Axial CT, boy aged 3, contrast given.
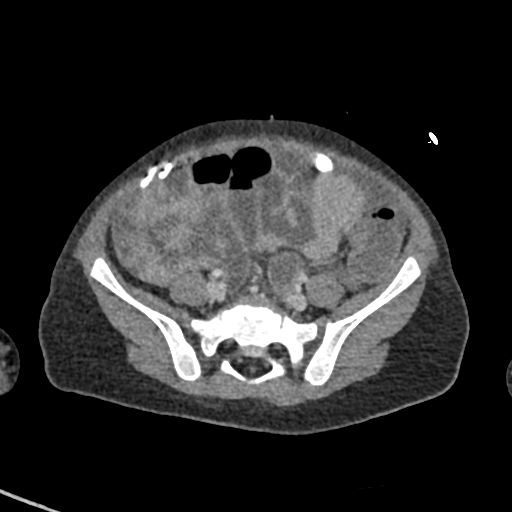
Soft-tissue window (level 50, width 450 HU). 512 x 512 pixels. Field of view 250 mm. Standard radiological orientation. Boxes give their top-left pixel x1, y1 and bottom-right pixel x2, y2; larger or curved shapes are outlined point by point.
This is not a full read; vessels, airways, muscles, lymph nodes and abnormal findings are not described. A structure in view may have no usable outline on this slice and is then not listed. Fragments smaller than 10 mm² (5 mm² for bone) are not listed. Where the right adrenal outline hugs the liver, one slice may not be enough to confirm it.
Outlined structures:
The small intestine is at outline [253, 141, 310, 148, 363, 170, 399, 199, 405, 210, 405, 222, 393, 206, 381, 203, 362, 211, 350, 223, 333, 257, 314, 260, 292, 247, 276, 246, 270, 250, 258, 250, 251, 258, 248, 271, 238, 276, 221, 267, 199, 268, 182, 273, 166, 286, 159, 286, 123, 266, 114, 250, 110, 220, 116, 202, 130, 186, 152, 170, 182, 156, 215, 146] with a hole [244, 143, 261, 144, 272, 151, 276, 166, 267, 177, 257, 181, 231, 178, 222, 187, 194, 187, 189, 183, 188, 165, 196, 155, 216, 150, 231, 151]. Large intestine: outline [245, 145, 262, 146, 270, 151, 274, 160, 274, 166, 270, 173, 259, 179, 232, 176, 221, 186, 197, 186, 190, 182, 190, 164, 195, 158, 214, 152, 232, 153]; outline [283, 253, 292, 253, 298, 256, 303, 264, 303, 267, 299, 272, 292, 288, 285, 293, 277, 293, 274, 291, 270, 284, 268, 277, 268, 264, 271, 259]; outline [384, 205, 395, 210, 403, 225, 404, 236, 399, 252, 380, 280, 372, 283, 365, 282, 357, 291, 352, 290, 331, 273, 328, 264, 335, 260, 343, 264, 347, 260, 351, 247, 348, 237, 356, 221, 364, 213]. Skeleton at outline [98, 259, 104, 261, 116, 281, 132, 298, 170, 318, 177, 324, 184, 339, 192, 348, 199, 365, 199, 374, 194, 379, 185, 379, 179, 375, 174, 365, 168, 343, 159, 327, 140, 309, 123, 299, 91, 274, 93, 265]; outline [238, 305, 264, 307, 298, 324, 313, 324, 316, 327, 315, 335, 303, 343, 302, 354, 297, 361, 292, 360, 288, 349, 281, 342, 273, 341, 262, 347, 251, 344, 242, 345, 231, 337, 221, 340, 211, 354, 206, 354, 202, 348, 203, 337, 193, 327, 193, 321, 209, 321]; x1=222 y1=362 x2=242 y2=379; x1=256 y1=363 x2=283 y2=382; outline [409, 258, 412, 258, 419, 268, 419, 274, 416, 278, 353, 328, 343, 341, 329, 376, 319, 385, 312, 384, 306, 378, 305, 373, 324, 339, 326, 326, 329, 323, 353, 315, 376, 299, 393, 281]. Outer skin contour at x1=1 y1=332 x2=19 y2=393; outline [232, 118, 302, 120, 344, 134, 386, 162, 425, 201, 447, 243, 469, 322, 459, 370, 442, 393, 354, 425, 309, 435, 276, 435, 142, 411, 66, 391, 50, 380, 40, 353, 38, 324, 58, 257, 84, 209, 115, 176, 161, 142, 193, 126].